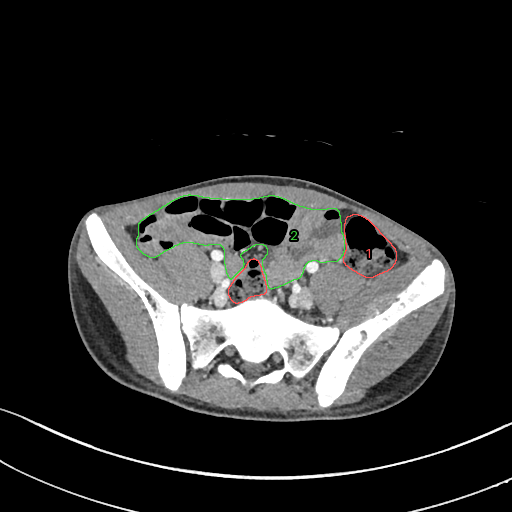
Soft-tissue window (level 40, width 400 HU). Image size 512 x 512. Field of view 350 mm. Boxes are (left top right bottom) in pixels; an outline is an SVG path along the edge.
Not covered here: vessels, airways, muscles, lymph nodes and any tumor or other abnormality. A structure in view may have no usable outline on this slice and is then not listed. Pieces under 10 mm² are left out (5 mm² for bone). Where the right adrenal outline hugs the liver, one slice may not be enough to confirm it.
Axial CT image, male aged 16, with contrast.
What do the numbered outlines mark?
1: large intestine
2: small intestine
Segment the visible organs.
Small intestine at outline M188 194L222 199L274 195L311 209L336 208L344 239L343 254L337 261H309L299 278L271 289L262 266V259L267 253L262 244H256L240 255L243 267L231 279L226 273L224 250L219 244L183 242L155 257L143 254L136 246L140 220Z. Large intestine: outline M253 258L258 260L261 266V270L266 284V292L264 294L251 296L242 302L235 303L230 299L228 295V288L235 277L245 267L247 262Z; outline M352 214H358L368 219L395 248V263L387 271L373 277H365L349 268L343 262L346 249L344 223L346 217Z. Bones: outline M92 214L101 220L133 271L165 300L176 305L179 312L184 303L199 309L226 310L249 300L264 299L307 324L337 328L336 341L302 376L286 371L275 383H255L260 377L284 368V358L279 351L253 362L243 358L233 344H228L207 364L194 367L190 343L181 322L185 374L177 389L168 388L158 370V344L152 319L137 292L96 253L86 228V221Z; outline M226 364L238 372L245 382L243 383L237 378L226 377L222 375L219 372L218 367L220 365Z; outline M434 260H438L444 268L443 291L386 328L362 352L348 376L343 391L329 405H320L316 391L318 377L343 334L350 328L375 317L377 312L383 313L397 302L400 299L398 295Z. Skin surface at outline M247 175L296 178L329 188L411 230L444 257L455 288L449 334L429 376L406 398L375 413L343 419L262 421L221 417L186 409L131 389L110 377L89 354L74 320L68 285L70 245L83 217L101 206L180 190L216 178Z.